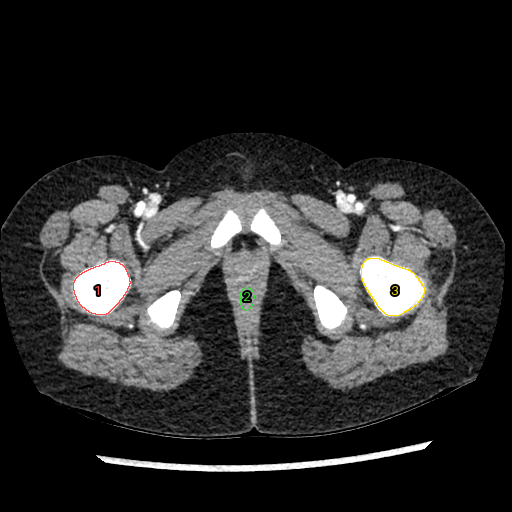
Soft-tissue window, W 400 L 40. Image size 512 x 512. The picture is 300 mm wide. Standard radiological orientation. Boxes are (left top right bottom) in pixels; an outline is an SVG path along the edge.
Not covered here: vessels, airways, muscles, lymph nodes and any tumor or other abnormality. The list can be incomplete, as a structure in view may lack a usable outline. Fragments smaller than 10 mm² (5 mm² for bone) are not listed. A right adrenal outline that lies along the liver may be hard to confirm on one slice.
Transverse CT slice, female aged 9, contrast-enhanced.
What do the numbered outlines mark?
1: right proximal femur
2: rectum
3: left proximal femur
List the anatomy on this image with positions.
Rectum: (240 287 254 310)
Right proximal femur: (73 261 130 314)
Left proximal femur: outline M368 258H379L413 272L424 287V293L417 304L399 315L385 314L377 306L361 278L362 264Z
Other bones: (147 290 180 328); outline M229 210L232 211L238 217L241 229L223 245L219 247H212L210 244L211 237Z; outline M261 209L265 211L280 233V242L278 244L270 243L261 235L253 231L250 227L255 215Z; (313 286 347 328)
Outer skin contour: outline M239 132L294 138L343 163L374 157L418 162L450 175L477 199L501 237L503 276L491 337L477 372L468 382L406 412L348 431L309 437L247 433L221 439L169 437L136 431L98 415L60 405L39 389L22 358L1 298V223L17 202L43 176L76 160L116 155L149 166H161L197 142Z